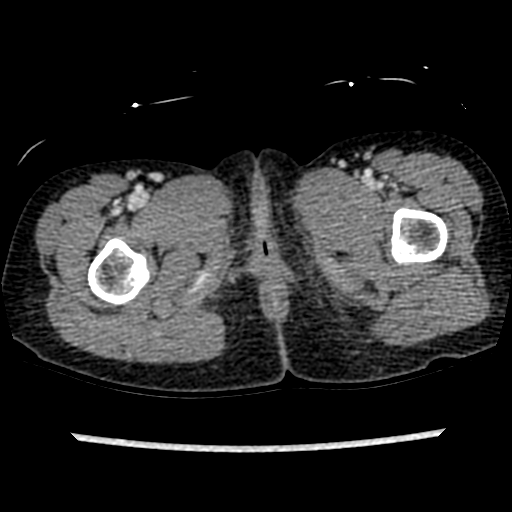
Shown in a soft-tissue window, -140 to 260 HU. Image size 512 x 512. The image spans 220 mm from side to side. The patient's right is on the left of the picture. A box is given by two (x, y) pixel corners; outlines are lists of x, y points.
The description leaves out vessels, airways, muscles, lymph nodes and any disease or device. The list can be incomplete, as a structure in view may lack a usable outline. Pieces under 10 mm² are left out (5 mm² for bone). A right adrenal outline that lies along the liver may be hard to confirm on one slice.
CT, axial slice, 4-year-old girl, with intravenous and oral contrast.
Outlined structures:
Right proximal femur at outline (114, 238) (120, 240) (135, 254) (144, 258) (148, 270) (148, 276) (140, 290) (131, 299) (122, 303) (111, 303) (100, 298) (90, 288) (87, 278) (89, 267) (106, 244). Left proximal femur: outline (400, 209) (428, 212) (442, 220) (446, 230) (446, 239) (439, 256) (429, 261) (407, 263) (398, 261) (395, 258) (391, 245) (393, 218) (394, 214). Outer skin contour: outline (394, 130) (433, 131) (461, 141) (487, 164) (510, 207) (510, 303) (495, 339) (482, 351) (399, 377) (367, 383) (324, 384) (285, 380) (244, 390) (176, 393) (117, 385) (64, 369) (37, 357) (16, 337) (1, 303) (1, 261) (26, 203) (52, 176) (75, 166) (118, 159) (161, 159) (204, 165) (251, 149) (273, 149) (309, 158) (347, 138).